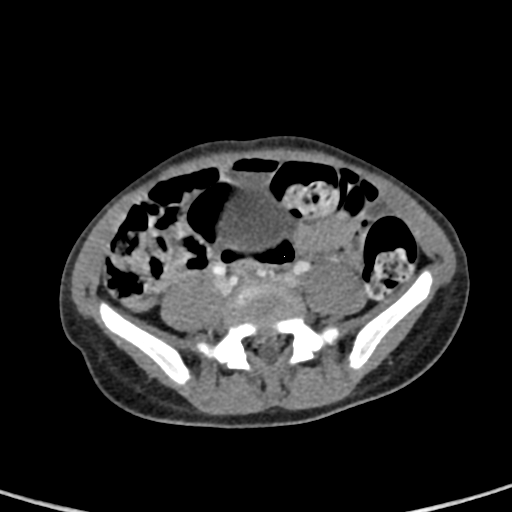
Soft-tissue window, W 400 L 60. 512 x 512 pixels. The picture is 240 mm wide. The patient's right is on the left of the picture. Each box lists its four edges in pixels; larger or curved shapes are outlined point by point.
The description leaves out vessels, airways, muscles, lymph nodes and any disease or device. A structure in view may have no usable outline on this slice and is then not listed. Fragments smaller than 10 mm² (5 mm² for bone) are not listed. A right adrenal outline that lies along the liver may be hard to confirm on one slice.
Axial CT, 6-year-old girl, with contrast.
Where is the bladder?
Outline (249, 190) (267, 192) (279, 208) (286, 226) (283, 236) (278, 241) (258, 249) (234, 247) (227, 243) (222, 235) (222, 223) (228, 205) (238, 195).
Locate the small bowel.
Outline (247, 156) (277, 159) (279, 164) (264, 189) (246, 189) (228, 202) (220, 225) (225, 243) (217, 251) (215, 263) (200, 272) (171, 273) (168, 264) (149, 249) (150, 214) (134, 200) (167, 176); outline (335, 215) (343, 216) (353, 223) (361, 256) (361, 264) (358, 270) (342, 263) (300, 257) (300, 251) (296, 242) (297, 228) (301, 224) (318, 222); outline (341, 167) (349, 168) (373, 183) (391, 200) (396, 208) (396, 211) (381, 213) (375, 217) (372, 217) (367, 214) (366, 195) (359, 186) (348, 182) (346, 177) (339, 169).
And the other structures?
- Large bowel: outline (133, 203) (146, 211) (149, 218) (147, 248) (166, 264) (170, 276) (165, 291) (155, 305) (140, 313) (130, 311) (117, 303) (107, 293) (102, 282) (102, 262) (107, 244); outline (287, 159) (308, 159) (335, 165) (349, 184) (363, 192) (366, 198) (364, 211) (368, 216) (374, 219) (382, 214) (395, 213) (404, 218) (417, 241) (418, 259) (411, 275) (396, 290) (380, 300) (368, 296) (360, 273) (362, 255) (354, 223) (338, 213) (301, 223) (296, 228) (295, 243) (299, 256) (289, 265) (241, 263) (226, 266) (220, 262) (219, 253) (226, 246) (244, 252) (259, 252) (277, 245) (286, 237) (288, 219) (267, 185) (279, 165)
- Bone: outline (102, 304) (105, 304) (125, 320) (176, 351) (187, 369) (189, 377) (183, 383) (178, 383) (149, 355) (107, 327) (100, 313) (100, 306); outline (243, 324) (251, 324) (255, 328) (255, 331) (253, 333) (244, 336) (240, 340) (246, 356) (246, 361) (249, 366) (248, 369) (230, 368) (228, 367) (226, 362) (221, 362) (214, 356) (209, 356) (199, 348) (199, 344) (204, 344) (209, 349) (213, 349) (229, 333) (231, 328); outline (294, 318) (300, 318) (306, 326) (318, 335) (321, 335) (329, 329) (335, 329) (337, 331) (337, 334) (331, 342) (325, 341) (317, 350) (313, 351) (313, 356) (311, 358) (292, 363) (290, 360) (293, 355) (294, 349) (294, 335) (291, 332) (279, 331) (276, 325) (281, 321); outline (426, 271) (431, 276) (431, 284) (426, 297) (384, 334) (361, 366) (358, 368) (352, 367) (350, 365) (350, 355) (361, 330) (395, 303)
- Body surface (skin): outline (273, 135) (302, 136) (339, 148) (399, 179) (445, 216) (459, 238) (469, 275) (467, 304) (454, 337) (438, 360) (406, 386) (378, 399) (304, 423) (250, 429) (196, 427) (152, 421) (121, 409) (96, 386) (62, 325) (60, 284) (74, 244) (111, 199) (174, 154) (203, 142)